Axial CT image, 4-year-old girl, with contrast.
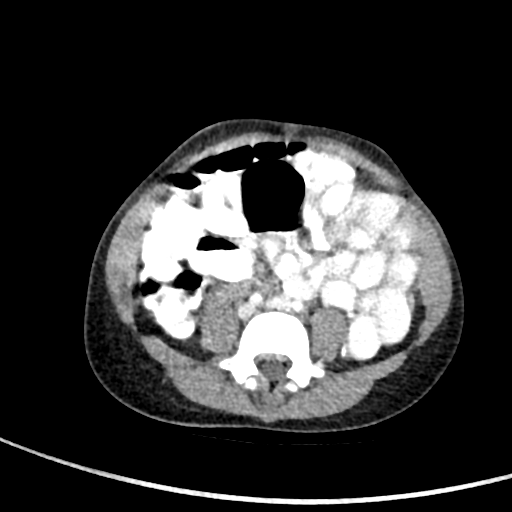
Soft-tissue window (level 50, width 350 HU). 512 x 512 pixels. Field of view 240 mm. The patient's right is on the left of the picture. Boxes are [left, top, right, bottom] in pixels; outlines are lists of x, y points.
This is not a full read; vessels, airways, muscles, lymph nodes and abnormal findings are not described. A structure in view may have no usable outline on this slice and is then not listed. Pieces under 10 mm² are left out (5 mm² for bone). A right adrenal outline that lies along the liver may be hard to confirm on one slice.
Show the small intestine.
Outline 307,152 341,157 351,166 359,187 378,187 400,196 419,229 416,250 420,264 412,288 414,307 411,325 399,342 382,346 366,359 353,359 349,352 348,330 356,317 355,311 320,300 295,299 280,292 266,295 252,291 224,300 204,301 207,276 195,269 186,257 177,261 177,273 169,279 162,279 147,268 142,258 144,237 164,196 167,181 174,173 186,169 202,181 237,174 238,202 248,231 259,238 277,239 281,249 290,254 301,268 313,266 317,261 305,226 307,184 301,171 292,163 294,158; about 65.4 cm² on this slice.
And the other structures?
Large intestine: outline 182,259 185,259 196,272 205,277 205,285 195,311 193,331 187,337 179,339 168,334 150,315 139,297 138,281 146,269 160,280 171,280 178,274 180,270 178,263; outline 263,140 295,140 308,145 301,153 282,161 297,169 305,182 303,223 297,237 300,245 314,259 311,265 302,266 293,254 283,248 277,237 257,235 248,228 239,191 243,170 202,178 190,168 215,152; [339, 342, 348, 358]; [346, 312, 354, 322]; about 24.1 cm² on this slice
Skeleton: outline 268,313 284,313 299,320 307,335 310,362 313,365 320,364 322,376 313,375 306,385 298,386 292,391 286,387 289,383 295,383 286,375 292,366 292,361 283,354 263,353 253,358 258,372 249,377 256,382 252,389 236,381 229,369 220,366 220,362 237,353 248,323 257,316
Outer skin contour: outline 236,117 262,117 329,126 369,140 394,160 443,228 462,281 464,317 461,335 455,353 438,381 422,398 397,415 368,427 337,433 294,434 186,427 134,411 116,399 95,375 85,350 84,309 92,261 106,226 134,188 181,143 207,126